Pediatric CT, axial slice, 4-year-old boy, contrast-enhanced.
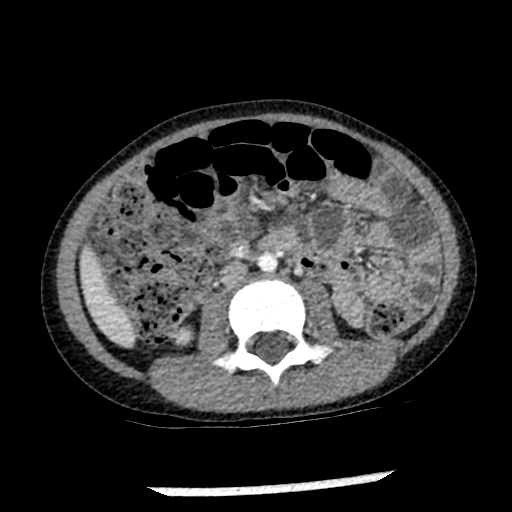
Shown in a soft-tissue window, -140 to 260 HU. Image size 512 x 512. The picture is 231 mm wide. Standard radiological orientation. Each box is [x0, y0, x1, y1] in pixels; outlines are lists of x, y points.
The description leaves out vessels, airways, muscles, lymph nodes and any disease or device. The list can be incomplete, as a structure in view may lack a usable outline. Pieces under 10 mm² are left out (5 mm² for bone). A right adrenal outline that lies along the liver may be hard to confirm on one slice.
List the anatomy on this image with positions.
| Organ or tissue | Where |
|---|---|
| Liver | outline 86,244 91,248 95,261 114,299 131,324 135,338 134,344 131,346 122,346 111,340 98,327 90,314 84,297 79,271 80,254 83,246 |
| Small bowel | outline 246,118 299,121 356,136 415,186 435,218 442,257 439,296 427,315 416,319 401,302 371,300 362,327 357,328 336,313 330,284 303,270 288,253 271,248 251,259 241,246 235,246 230,258 219,263 187,240 172,208 148,191 143,163 152,152 168,142 |
| Large bowel | outline 135,165 141,168 148,194 169,208 183,238 202,251 214,266 213,281 202,303 161,346 147,346 138,339 131,320 98,262 91,240 98,211 120,177; outline 376,302 394,303 403,306 413,319 413,325 402,333 390,337 375,338 370,336 365,330 365,320 369,310 |
| Right kidney | [174, 326, 194, 346] |
| Bone | outline 268,281 282,282 294,290 301,298 304,308 301,330 303,341 310,348 327,348 319,362 308,359 301,364 286,367 280,373 277,383 259,368 242,369 236,366 230,371 215,363 220,358 234,354 239,346 239,338 230,324 232,299 245,286 with a hole 277,328 298,339 297,346 278,364 270,366 245,350 245,342 256,331 |
| Body surface (skin) | outline 259,100 302,101 345,114 403,144 435,172 461,210 473,243 475,288 467,315 448,346 418,375 391,393 356,407 305,417 208,423 142,413 119,405 96,392 72,371 47,329 41,301 41,275 54,227 86,180 151,128 199,108 |